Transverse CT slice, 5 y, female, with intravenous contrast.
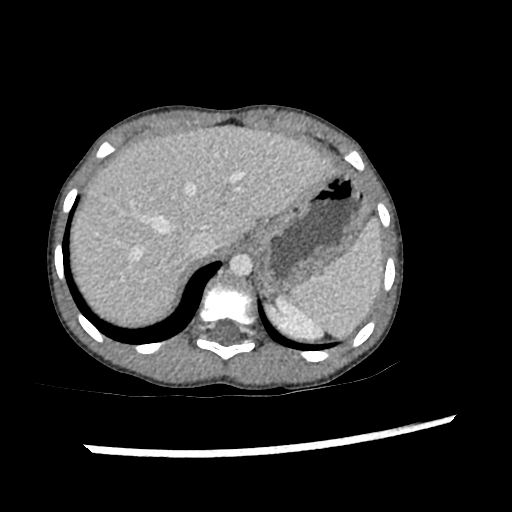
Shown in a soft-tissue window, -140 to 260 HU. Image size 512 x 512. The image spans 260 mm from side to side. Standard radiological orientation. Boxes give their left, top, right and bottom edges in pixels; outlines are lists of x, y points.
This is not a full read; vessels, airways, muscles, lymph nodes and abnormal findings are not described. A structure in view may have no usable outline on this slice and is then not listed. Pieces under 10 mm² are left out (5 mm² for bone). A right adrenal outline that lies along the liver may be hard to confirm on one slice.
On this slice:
[{"structure": "right lung", "location": ["left=63, top=243, right=66, bottom=258", "outline (214, 263) (217, 263) (218, 267) (203, 286) (197, 307) (185, 326) (164, 339) (147, 343) (119, 341) (103, 333) (80, 310) (72, 294) (66, 272) (67, 265) (70, 279) (77, 293) (87, 309) (98, 320) (122, 330) (143, 330) (169, 318) (180, 305) (190, 279) (201, 268)"]},
{"structure": "liver", "location": ["outline (220, 126) (260, 128) (289, 136) (321, 151) (335, 164) (335, 169) (273, 217) (223, 249) (190, 264) (179, 282) (169, 311) (163, 317) (133, 326) (105, 318) (80, 290) (72, 268) (71, 229) (85, 186) (113, 155) (138, 137)"]},
{"structure": "spinal canal", "location": ["left=208, top=320, right=242, bottom=345"]},
{"structure": "esophagus", "location": ["left=246, top=226, right=266, bottom=249"]},
{"structure": "left adrenal gland", "location": ["left=259, top=273, right=276, bottom=299"]},
{"structure": "left lung", "location": ["outline (263, 315) (272, 328) (282, 337) (296, 344) (311, 347) (297, 348) (285, 345) (273, 339) (265, 327) (262, 317)"]},
{"structure": "stomach", "location": ["outline (341, 168) (351, 170) (363, 181) (371, 198) (371, 213) (342, 255) (316, 275) (280, 293) (263, 266) (268, 223)"]},
{"structure": "left kidney", "location": ["outline (278, 295) (285, 298) (304, 312) (321, 328) (323, 334) (315, 340) (302, 340) (290, 337) (282, 332) (273, 323) (266, 310) (266, 303) (271, 304)"]},
{"structure": "spleen", "location": ["outline (373, 216) (379, 219) (382, 242) (379, 291) (361, 323) (340, 338) (322, 327) (286, 294) (297, 284) (318, 276) (343, 256)"]},
{"structure": "skeleton", "location": ["left=54, top=246, right=63, bottom=277", "left=63, top=189, right=76, bottom=211", "left=79, top=315, right=102, bottom=341", "left=97, top=142, right=114, bottom=157", "left=136, top=343, right=160, bottom=354", "outline (199, 339) (213, 341) (222, 346) (242, 344) (246, 341) (248, 343) (252, 342) (254, 346) (247, 352) (238, 352) (225, 359) (209, 349) (201, 348) (197, 344) (197, 341)", "left=201, top=286, right=251, bottom=323", "left=301, top=351, right=327, bottom=362", "left=345, top=151, right=363, bottom=169", "left=353, top=323, right=373, bottom=346", "left=377, top=204, right=389, bottom=226", "left=384, top=258, right=394, bottom=289"]},
{"structure": "outer skin contour", "location": ["outline (265, 104) (305, 110) (338, 127) (361, 147) (385, 184) (397, 214) (403, 251) (399, 301) (386, 335) (372, 353) (343, 375) (320, 387) (300, 391) (256, 391) (220, 385) (170, 388) (103, 364) (70, 336) (52, 298) (48, 269) (50, 227) (54, 207) (66, 179) (105, 131) (136, 113) (161, 106) (225, 109)"]}]